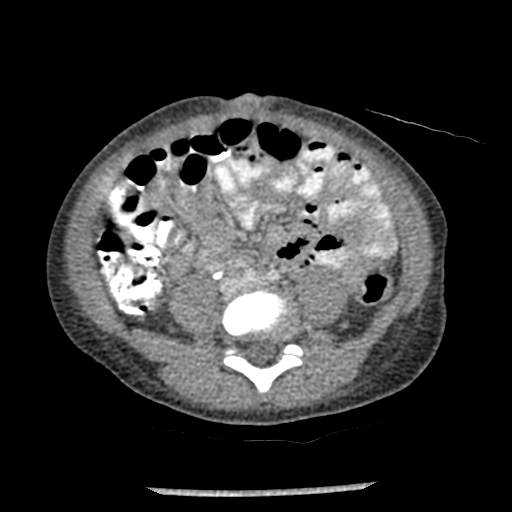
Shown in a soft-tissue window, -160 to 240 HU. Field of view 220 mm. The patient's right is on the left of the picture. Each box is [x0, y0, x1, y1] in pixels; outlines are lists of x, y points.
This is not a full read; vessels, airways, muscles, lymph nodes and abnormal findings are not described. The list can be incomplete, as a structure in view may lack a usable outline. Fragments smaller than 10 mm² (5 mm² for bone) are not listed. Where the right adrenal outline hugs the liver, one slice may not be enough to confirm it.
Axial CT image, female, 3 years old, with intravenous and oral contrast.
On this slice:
| Label | Position |
|---|---|
| Small intestine | outline 210,125 215,126 217,136 226,148 243,158 261,153 280,169 291,167 304,155 310,137 331,141 352,152 372,171 386,198 398,239 393,257 388,262 366,261 351,294 325,267 317,266 291,277 279,271 260,252 247,246 236,249 218,269 190,270 171,283 161,246 113,225 98,224 96,218 116,178 134,157 165,140 |
| Large intestine | outline 102,226 119,230 161,250 164,299 160,311 154,316 143,320 133,318 121,311 111,299 100,272 95,249 96,233; outline 231,116 268,120 296,131 304,139 302,153 295,161 286,166 275,164 260,151 242,155 227,146 218,132 218,121; [357, 262, 392, 308] |
| Skeleton | [222, 291, 283, 335]; outline 290,344 293,344 301,349 302,353 298,356 301,363 299,365 290,367 277,375 272,380 266,391 260,391 246,375 224,363 224,359 226,357 229,355 233,355 244,359 250,365 256,368 270,368 279,362 285,354 284,349 |
| Outer skin contour | outline 246,94 292,98 361,123 416,170 442,209 447,241 446,319 441,341 422,372 404,388 385,398 345,412 279,425 239,426 206,421 156,403 129,388 81,351 57,319 47,286 48,241 67,192 88,162 124,129 167,104 196,96 |